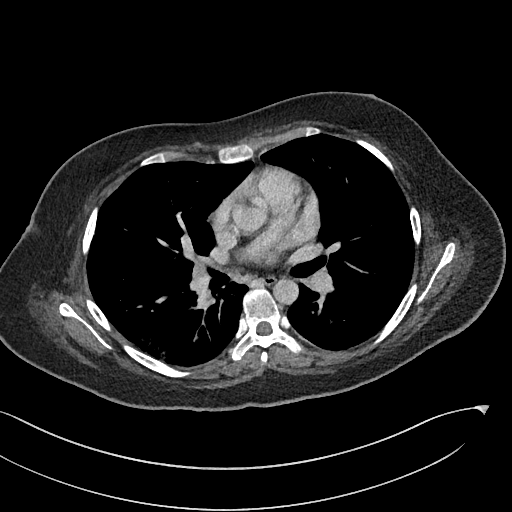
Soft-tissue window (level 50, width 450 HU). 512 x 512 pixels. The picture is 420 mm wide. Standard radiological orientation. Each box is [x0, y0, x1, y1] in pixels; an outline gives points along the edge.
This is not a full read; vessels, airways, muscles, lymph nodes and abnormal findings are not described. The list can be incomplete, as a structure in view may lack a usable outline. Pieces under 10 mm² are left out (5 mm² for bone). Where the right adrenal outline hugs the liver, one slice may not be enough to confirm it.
Axial CT image, 15-year-old boy, contrast given.
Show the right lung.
Outline 179,160 206,164 253,163 252,170 209,216 215,237 215,245 209,253 197,255 189,237 185,234 181,237 183,255 193,263 189,287 197,295 199,308 205,309 214,301 209,288 211,269 247,287 237,330 231,341 214,358 193,366 169,364 127,340 94,301 86,274 87,255 103,201 139,167.
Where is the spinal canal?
At [256, 321, 271, 335].
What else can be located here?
- Left lung: outline 316,134 353,142 372,154 391,173 405,199 413,238 411,277 399,304 372,335 344,349 327,349 313,343 299,333 288,318 288,311 300,295 302,285 319,295 312,302 317,305 317,310 311,311 317,316 322,312 326,297 336,289 325,264 304,277 293,275 291,270 320,256 324,256 327,263 330,255 342,247 342,242 338,239 325,245 319,239 322,225 320,200 312,184 299,173 262,158 262,155 287,142 with a hole 344,260 369,273 361,274 347,266
- Heart: outline 263,163 291,172 312,187 317,200 319,227 311,239 283,257 269,265 254,267 238,261 218,243 211,216 220,203
- Esophagus: [263, 277, 276, 285]
- Bones: outline 62,303 67,304 79,317 94,330 109,347 106,347 82,321 73,316 62,315 59,311 60,304; outline 94,210 96,210 95,226 88,247 84,252 82,247 84,234 90,216; outline 88,300 94,303 101,311 108,323 109,329 106,329 99,324 90,313 87,306; outline 125,346 129,346 178,372 187,373 182,376 174,377 153,370 134,359 126,351 124,347; [142, 156, 164, 164]; [219, 146, 252, 162]; outline 256,289 265,290 273,299 279,314 278,327 295,341 300,348 299,350 293,351 285,344 275,341 266,347 255,344 248,348 238,360 232,358 233,350 249,329 247,327 241,332 239,337 236,336 240,327 240,321 246,318 244,298 248,293 with a hole 264,320 270,323 273,331 269,335 259,336 255,332 256,326 260,321; [261, 352, 267, 361]; [282, 317, 289, 327]; [305, 127, 318, 134]; outline 359,140 366,142 376,148 387,159 391,167 361,145 358,142; outline 414,285 416,287 415,293 406,312 395,327 386,336 377,341 402,300; [410, 208, 420, 242]; outline 451,243 453,244 452,258 443,265 435,274 430,286 424,296 419,301 418,299 426,290 432,276 440,263 447,246
- Skin surface: outline 316,92 371,94 403,111 424,130 494,211 505,241 503,273 483,311 466,328 393,371 353,389 280,405 225,411 142,409 116,403 35,367 1,343 1,262 24,232 46,185 70,157 102,138 130,128 163,123 216,122